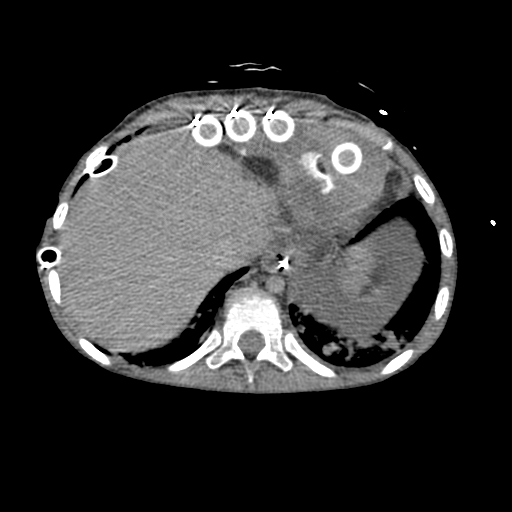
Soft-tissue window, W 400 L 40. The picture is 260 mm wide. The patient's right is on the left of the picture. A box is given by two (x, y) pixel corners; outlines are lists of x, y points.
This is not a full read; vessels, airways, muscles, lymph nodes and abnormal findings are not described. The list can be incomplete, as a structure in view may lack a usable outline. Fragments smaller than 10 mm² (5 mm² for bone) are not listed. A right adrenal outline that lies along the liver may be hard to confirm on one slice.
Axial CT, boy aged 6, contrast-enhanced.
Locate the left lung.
Outline (409, 189) (419, 195) (438, 232) (442, 275) (431, 312) (414, 339) (387, 359) (361, 369) (331, 365) (311, 352) (298, 337) (289, 319) (288, 306) (296, 304) (358, 341) (379, 330) (416, 275) (419, 261) (416, 247) (410, 235) (400, 227) (382, 229) (354, 244) (349, 242).
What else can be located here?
- Spinal canal: (239, 330)-(264, 353)
- Right lung: outline (238, 270) (243, 270) (243, 272) (224, 293) (223, 301) (215, 312) (212, 322) (199, 336) (197, 346) (189, 354) (169, 363) (159, 365) (149, 365) (144, 362) (136, 363) (126, 357) (133, 357) (162, 348) (177, 339) (186, 329) (192, 329) (196, 325) (196, 322) (193, 320) (201, 316) (198, 309) (209, 293) (223, 278)
- Heart: outline (267, 109) (321, 118) (379, 150) (387, 166) (385, 180) (376, 199) (360, 217) (331, 233) (304, 229) (288, 203) (276, 170) (252, 152) (240, 137) (239, 124)
- Esophagus: (260, 245)-(302, 275)
- Liver: outline (165, 132) (186, 133) (198, 146) (219, 150) (264, 183) (275, 196) (277, 232) (250, 262) (226, 273) (208, 290) (191, 319) (171, 340) (141, 351) (102, 347) (80, 329) (64, 305) (62, 229) (84, 184) (116, 168) (120, 146)
- Stomach: (335, 244)-(377, 297)
- Bones: (48, 272)-(60, 302); (53, 203)-(67, 228); (80, 339)-(109, 364); (86, 147)-(105, 166); outline (215, 330) (220, 336) (220, 342) (216, 346) (205, 353) (191, 365) (181, 370) (173, 371) (169, 368) (197, 350); outline (254, 294) (267, 296) (277, 306) (277, 316) (281, 328) (279, 340) (282, 351) (291, 363) (290, 368) (284, 370) (268, 359) (256, 361) (258, 354) (266, 344) (263, 334) (253, 327) (244, 330) (237, 341) (237, 346) (247, 362) (245, 364) (239, 358) (231, 357) (217, 368) (211, 368) (206, 364) (206, 360) (224, 343) (224, 326) (228, 320) (226, 312) (230, 304) (237, 298); outline (289, 333) (308, 355) (328, 368) (333, 373) (333, 375) (323, 376) (315, 372) (289, 351) (285, 346) (285, 337); (382, 350)-(412, 373); (414, 175)-(434, 203); (435, 288)-(448, 318); (440, 229)-(451, 256)
- Skin surface: outline (252, 86) (316, 93) (370, 118) (412, 153) (443, 203) (455, 248) (455, 282) (449, 312) (431, 346) (412, 364) (390, 377) (357, 387) (296, 393) (234, 393) (155, 383) (116, 373) (86, 357) (65, 338) (50, 313) (38, 271) (40, 241) (60, 191) (80, 159) (131, 112) (156, 98) (183, 91)